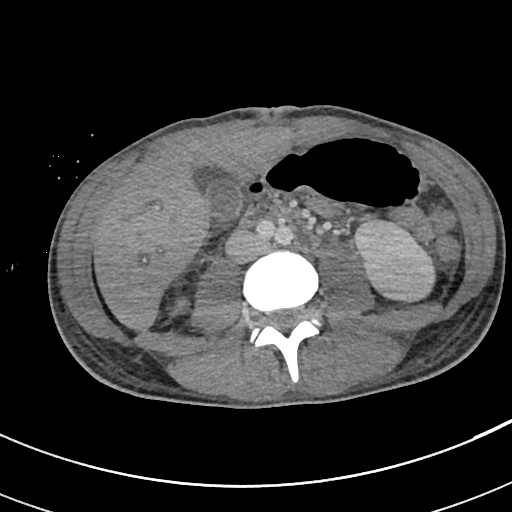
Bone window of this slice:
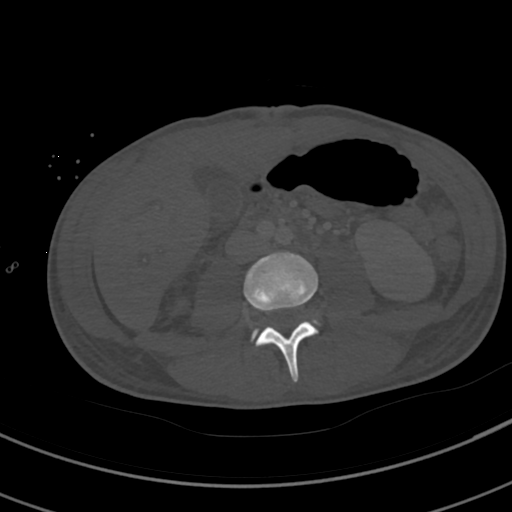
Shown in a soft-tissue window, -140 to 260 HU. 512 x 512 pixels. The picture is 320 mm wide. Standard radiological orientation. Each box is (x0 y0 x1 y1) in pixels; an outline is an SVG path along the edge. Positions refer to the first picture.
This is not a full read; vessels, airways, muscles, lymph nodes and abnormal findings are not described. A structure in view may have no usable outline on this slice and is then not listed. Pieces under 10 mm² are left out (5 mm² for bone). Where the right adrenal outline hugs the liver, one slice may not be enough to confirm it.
Axial CT image, 16 y, male, contrast given.
On this slice:
Liver: outline M304 124H328L346 132L307 145H296L252 179L240 180L210 163L201 164L192 171L191 182L201 197L209 221L205 237L190 262L163 290L152 324L147 329L137 330L122 323L110 310L98 283L94 267V239L106 208L127 175L152 156L178 146L264 126Z. The right kidney is at (169 297 191 315). Gallbladder: (205 178 242 219). Duodenum: outline M256 179H260L263 182L266 188V197L271 203L291 207L299 212L310 229L321 238V245L318 249L313 252L305 250L283 217L264 219L249 228L239 226L242 215L249 203L246 187L248 183Z. Stomach: outline M345 136L374 138L405 152L422 175L423 186L419 196L392 209L375 210L327 199L306 190L280 193L266 185L264 173L286 153L302 152L315 143Z. The small bowel is at (304 197 343 217); outline M408 206L418 208L425 215L432 228L434 234L433 238L425 241H420L403 226L386 217V215L390 212Z. The left kidney is at outline M372 219L387 220L402 228L431 260L434 281L424 298L411 302L398 301L383 295L372 285L355 243V233L359 225Z. Large bowel: (428 206 460 261). Bone at outline M282 251L297 254L312 266L317 274V289L301 305L269 311L259 310L244 295L246 273L260 258Z; outline M313 319L318 322V324H312L318 332L303 338L298 344V378L295 382L290 375L286 360L281 350L275 344L271 343L257 346L255 344V341L258 337L257 336L252 341L250 340L254 329H258V335L266 326H271L284 337L288 338L300 322L308 321L311 323Z. The body surface (skin) is at outline M320 104L365 112L436 138L459 153L488 185L503 222L505 271L497 310L476 347L446 371L403 387L341 401L256 409L147 399L114 389L92 376L65 345L56 327L48 295V256L52 236L65 204L80 182L123 148L180 120L249 106Z.